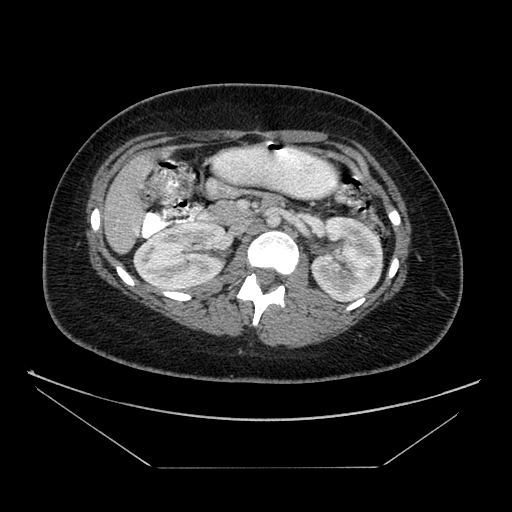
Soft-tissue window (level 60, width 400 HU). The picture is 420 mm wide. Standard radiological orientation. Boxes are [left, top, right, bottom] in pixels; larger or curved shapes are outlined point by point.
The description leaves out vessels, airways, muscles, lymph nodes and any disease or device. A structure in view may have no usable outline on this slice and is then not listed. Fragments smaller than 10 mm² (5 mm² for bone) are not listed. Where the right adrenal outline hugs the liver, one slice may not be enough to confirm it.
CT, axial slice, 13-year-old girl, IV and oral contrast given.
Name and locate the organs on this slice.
The spinal canal is at outline 260,270 270,271 273,273 274,277 271,282 268,284 263,284 258,280 258,273. The liver is at outline 162,150 171,153 151,168 141,185 143,216 136,237 126,252 118,253 109,243 104,230 104,206 108,191 119,172 131,160 148,152. Stomach at outline 267,140 301,148 326,159 338,172 333,192 320,199 301,200 260,185 233,185 217,178 210,171 206,161 220,150. Pancreas: outline 221,200 228,200 234,203 244,215 241,218 232,222 226,222 221,220 210,209 210,206 214,202. Duodenum: outline 204,209 209,209 216,218 216,220 209,221 197,219 196,216 198,213. Small intestine at outline 209,177 212,177 223,184 235,188 276,194 281,196 284,201 280,205 265,207 262,204 262,199 260,197 249,194 244,194 237,197 209,198 204,195 205,183. The large intestine is at outline 163,160 189,160 199,166 201,182 198,193 202,205 191,221 184,220 170,224 145,238 142,230 147,210 143,200 143,189 156,165; outline 348,174 359,178 366,186 376,212 390,232 388,237 380,238 364,221 351,215 350,208 347,205 337,201 334,198 334,192 339,178. The right kidney is at outline 192,222 216,224 225,230 225,262 220,271 199,285 179,290 162,289 144,280 133,260 138,248 167,228. The left kidney is at outline 332,217 350,218 366,226 377,238 382,251 382,266 377,281 363,294 349,301 339,301 329,296 312,273 313,261 318,256 329,254 334,250 335,244 321,234 324,223. Bones at outline 95,209 99,212 100,218 99,227 95,230 92,227 90,219 92,212; outline 118,266 126,272 133,280 133,285 126,283 120,277 116,269; outline 165,291 181,292 187,294 190,297 187,300 176,300 165,295 163,293; outline 252,274 255,275 256,283 263,294 268,294 277,289 279,286 284,287 283,306 279,304 270,304 262,312 256,324 253,323 255,310 254,303 251,300 243,300 237,296 246,278; outline 269,231 288,235 297,247 298,260 293,270 288,274 279,272 275,268 253,265 248,259 247,250 252,242 262,234; [347, 297, 364, 310]; [389, 210, 399, 224]; [389, 259, 398, 277]. Skin surface at outline 225,82 303,86 349,98 382,118 421,162 449,209 463,261 463,288 457,312 446,333 427,353 408,365 385,373 308,385 210,383 155,375 114,363 73,342 56,326 44,298 42,250 54,192 74,155 101,125 141,100 178,88.